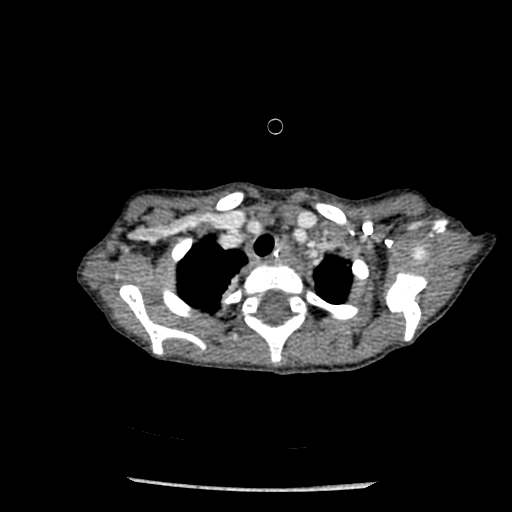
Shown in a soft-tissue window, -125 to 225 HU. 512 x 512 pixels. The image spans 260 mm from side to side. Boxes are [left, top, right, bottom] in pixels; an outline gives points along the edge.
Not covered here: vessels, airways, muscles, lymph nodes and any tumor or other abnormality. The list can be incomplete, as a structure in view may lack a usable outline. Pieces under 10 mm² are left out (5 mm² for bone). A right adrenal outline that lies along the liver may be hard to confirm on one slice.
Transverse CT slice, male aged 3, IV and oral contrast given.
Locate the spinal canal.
Outline 269,290 280,291 284,294 289,304 288,315 285,320 279,325 268,325 263,321 260,316 258,307 259,301 261,297.
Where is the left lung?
Outline 328,255 337,256 348,261 348,265 351,269 351,283 349,286 349,291 344,301 341,303 330,303 323,299 315,289 314,270.
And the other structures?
Right lung: outline 208,234 214,235 216,242 225,250 238,248 247,257 246,264 231,279 222,294 219,309 212,315 186,303 178,294 176,279 178,262 194,243
Esophagus: [273, 244, 289, 260]
Skeleton: outline 125,285 132,285 137,288 142,299 143,308 147,318 153,324 171,330 191,334 200,340 205,346 202,348 195,342 184,337 167,336 161,340 161,353 156,353 153,350 152,340 146,328 136,316 129,304 120,295 120,289 122,286; [165, 290, 187, 315]; [171, 240, 191, 259]; [217, 193, 242, 210]; [226, 291, 241, 303]; [243, 297, 257, 313]; outline 263,266 273,268 285,266 291,269 300,279 301,290 298,293 295,293 285,291 278,287 269,287 261,292 248,292 245,287 248,277 255,269; outline 296,296 304,304 305,309 302,313 304,318 302,322 284,340 279,352 279,360 273,361 269,343 263,336 246,322 245,318 246,316 255,318 262,325 269,328 278,328 284,326 291,319 298,316 301,313 299,311 294,311 290,305 290,300; outline 309,292 328,304 347,304 353,307 356,311 352,316 346,319 340,319 328,309 311,303 307,298 307,294; [317, 204, 345, 221]; [352, 260, 368, 278]; outline 399,273 414,277 421,277 426,283 425,286 414,297 414,301 420,310 420,317 411,337 408,340 405,338 406,319 404,313 400,310 391,310 387,303 388,292 396,281 397,275
Outer skin contour: outline 233,182 277,188 316,188 346,197 364,197 394,189 412,190 467,227 487,236 489,251 453,304 436,322 413,342 363,367 340,372 276,374 200,367 156,358 120,334 107,321 80,283 80,264 109,229 125,203 138,192 153,188 200,189